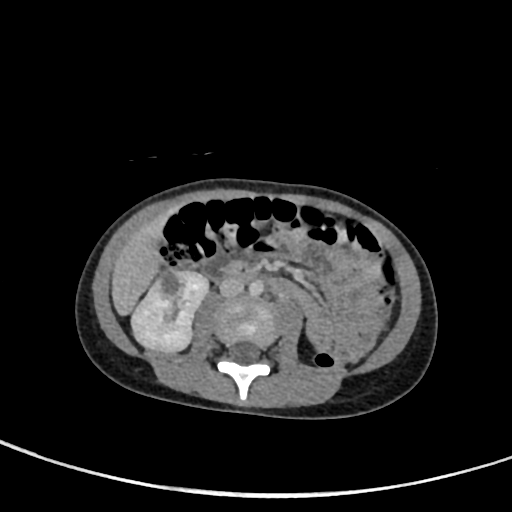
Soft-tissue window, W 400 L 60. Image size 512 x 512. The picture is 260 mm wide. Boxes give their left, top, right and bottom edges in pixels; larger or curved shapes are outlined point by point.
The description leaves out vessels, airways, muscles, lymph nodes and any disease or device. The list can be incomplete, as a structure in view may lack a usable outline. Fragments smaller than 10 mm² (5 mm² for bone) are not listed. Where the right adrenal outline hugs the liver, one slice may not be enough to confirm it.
Transverse CT slice, 4 y, female, with contrast.
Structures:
[{"structure": "liver", "location": ["outline (165, 211) (171, 212) (163, 224) (155, 245) (156, 267) (151, 281) (131, 310) (121, 314) (116, 309) (112, 294) (112, 279) (117, 259) (130, 237) (145, 223)"]},
{"structure": "duodenum", "location": ["left=223, top=259, right=256, bottom=282"]},
{"structure": "small intestine", "location": ["outline (327, 216) (339, 218) (346, 226) (351, 226) (357, 245) (365, 252) (383, 253) (379, 267) (381, 277) (386, 285) (395, 288) (389, 319) (375, 345) (354, 363) (338, 359) (327, 351) (317, 351) (306, 335) (306, 317) (298, 302) (290, 297) (273, 295) (265, 285) (269, 277) (286, 278) (329, 314) (331, 309) (321, 290) (319, 275) (312, 267) (290, 259) (271, 257) (262, 257) (252, 266) (242, 258) (233, 258) (221, 266) (225, 276) (221, 281) (214, 282) (201, 271) (204, 263) (219, 252) (219, 234) (229, 225) (235, 226) (233, 238) (242, 250) (252, 247) (261, 237) (262, 233) (254, 221) (291, 224) (297, 218) (308, 226) (306, 235) (309, 239) (333, 246) (339, 239) (339, 232) (333, 226) (322, 228)"]},
{"structure": "large intestine", "location": ["outline (248, 195) (274, 196) (321, 209) (324, 219) (319, 227) (322, 230) (334, 228) (336, 241) (330, 245) (310, 238) (307, 234) (311, 227) (298, 216) (291, 222) (259, 221) (255, 218) (251, 224) (259, 230) (260, 236) (249, 247) (241, 248) (237, 244) (235, 234) (238, 226) (227, 224) (217, 234) (217, 252) (199, 267) (156, 274) (159, 266) (157, 245) (166, 222) (173, 214) (191, 202)", "left=313, top=353, right=344, bottom=367", "outline (346, 219) (358, 220) (369, 228) (377, 237) (381, 249) (376, 252) (370, 252) (362, 248) (359, 245) (356, 238) (355, 227) (353, 225) (346, 224)", "left=381, top=249, right=396, bottom=285"]},
{"structure": "right kidney", "location": ["outline (181, 270) (199, 272) (208, 281) (207, 293) (193, 314) (191, 339) (183, 349) (176, 352) (145, 347) (132, 334) (132, 315) (160, 277)"]},
{"structure": "bones", "location": ["outline (221, 361) (233, 362) (241, 366) (265, 364) (269, 367) (269, 372) (266, 375) (257, 375) (253, 378) (247, 387) (245, 399) (242, 399) (240, 397) (240, 390) (238, 385) (233, 377) (228, 373) (221, 372) (218, 369) (217, 365)"]},
{"structure": "skin surface", "location": ["outline (213, 178) (329, 188) (370, 207) (409, 239) (431, 278) (437, 307) (437, 333) (429, 365) (407, 393) (379, 409) (350, 417) (267, 417) (191, 407) (142, 395) (116, 383) (91, 361) (78, 335) (75, 306) (80, 276) (94, 246) (107, 228) (138, 202) (175, 186)"]}]